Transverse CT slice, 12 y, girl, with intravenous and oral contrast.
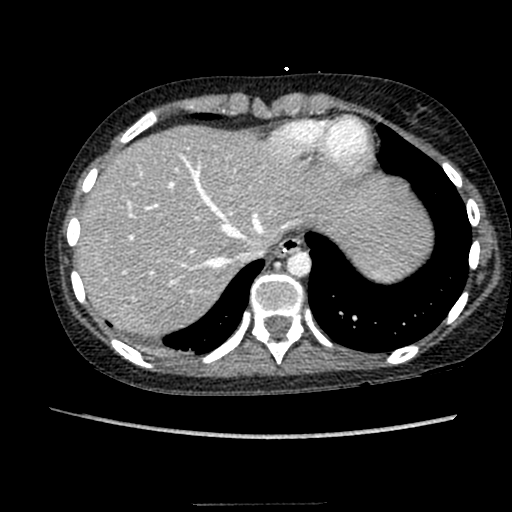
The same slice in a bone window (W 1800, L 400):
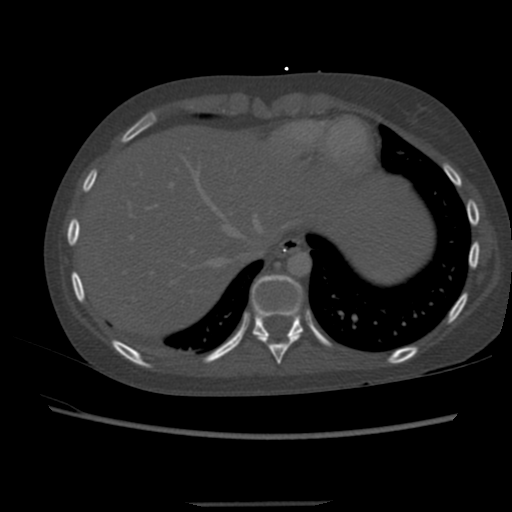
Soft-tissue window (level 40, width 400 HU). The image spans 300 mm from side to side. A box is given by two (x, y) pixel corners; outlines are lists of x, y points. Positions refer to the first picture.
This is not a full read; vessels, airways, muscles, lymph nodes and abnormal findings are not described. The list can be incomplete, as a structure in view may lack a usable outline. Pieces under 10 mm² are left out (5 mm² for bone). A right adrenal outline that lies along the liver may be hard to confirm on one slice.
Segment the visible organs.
Spinal canal: outline (273, 316) (282, 316) (289, 321) (289, 328) (285, 334) (281, 336) (275, 336) (267, 330) (265, 326) (265, 320). Right lung at outline (257, 260) (260, 260) (263, 264) (249, 285) (247, 303) (233, 330) (218, 345) (207, 351) (199, 352) (191, 347) (183, 349) (165, 343) (165, 339) (170, 335) (190, 327) (203, 318) (217, 303) (237, 275). Left lung at outline (380, 125) (392, 130) (443, 171) (465, 208) (471, 242) (465, 282) (443, 318) (430, 331) (410, 343) (385, 351) (364, 351) (333, 339) (314, 316) (308, 299) (312, 248) (306, 236) (316, 234) (329, 241) (362, 279) (380, 287) (405, 282) (432, 259) (436, 249) (436, 224) (411, 181) (382, 166) with a hole (353, 313) (358, 316) (354, 329) (351, 326). The heart is at outline (347, 113) (357, 116) (370, 127) (373, 166) (367, 172) (345, 173) (331, 164) (316, 148) (300, 154) (289, 154) (273, 147) (268, 141) (270, 132) (285, 122) (302, 118) (331, 119). The esophagus is at outline (291, 236) (300, 239) (301, 249) (283, 258) (276, 257) (274, 255) (274, 249) (277, 244) (283, 239). Left breast: outline (336, 76) (389, 80) (433, 98) (453, 116) (467, 134) (475, 147) (475, 157) (470, 164) (461, 165) (393, 119) (338, 95) (330, 86). Liver at outline (185, 124) (231, 130) (289, 158) (319, 156) (346, 177) (380, 172) (408, 181) (433, 224) (431, 253) (406, 277) (392, 283) (379, 283) (362, 275) (327, 235) (314, 229) (299, 228) (282, 234) (263, 256) (243, 265) (214, 304) (188, 325) (163, 335) (135, 334) (120, 329) (96, 310) (82, 279) (79, 260) (82, 206) (102, 172) (128, 145). Bones at (67, 219)-(79, 244); (72, 272)-(83, 300); (82, 170)-(97, 191); outline (116, 340) (136, 350) (139, 353) (142, 360) (147, 365) (139, 365) (122, 355) (113, 345) (113, 342); outline (149, 113) (154, 114) (154, 121) (139, 133) (127, 141) (124, 141) (122, 139) (124, 134) (139, 120); outline (246, 313) (249, 315) (249, 321) (237, 345) (217, 359) (208, 362) (206, 358) (237, 332) (243, 322) (244, 315); outline (253, 300) (263, 309) (272, 312) (285, 310) (294, 306) (297, 306) (298, 308) (297, 314) (299, 317) (299, 322) (302, 331) (298, 338) (287, 348) (280, 361) (276, 360) (268, 345) (270, 343) (284, 342) (287, 339) (287, 333) (292, 325) (293, 317) (290, 315) (282, 315) (279, 313) (273, 313) (265, 317) (263, 320) (263, 325) (268, 333) (268, 337) (266, 341) (262, 341) (253, 333) (255, 315) (252, 302); outline (280, 274) (288, 276) (293, 279) (300, 286) (300, 290) (299, 291) (291, 283) (287, 281) (271, 280) (260, 283) (253, 292) (253, 287) (260, 278) (263, 276); outline (307, 312) (309, 313) (314, 327) (326, 339) (328, 342) (327, 344) (321, 342) (310, 328) (306, 319); outline (409, 346) (413, 346) (416, 348) (416, 352) (410, 358) (398, 363) (392, 363) (389, 361) (389, 358) (395, 351); (444, 164)-(461, 185); (448, 294)-(467, 321); (467, 200)-(479, 224); (469, 243)-(479, 267). Skin surface: outline (302, 72) (361, 74) (401, 82) (434, 98) (465, 129) (510, 213) (510, 299) (495, 336) (474, 355) (422, 375) (308, 393) (172, 395) (123, 383) (95, 369) (72, 344) (60, 322) (44, 265) (44, 240) (50, 211) (62, 179) (82, 145) (111, 112) (133, 96) (155, 86) (202, 76) (271, 77).